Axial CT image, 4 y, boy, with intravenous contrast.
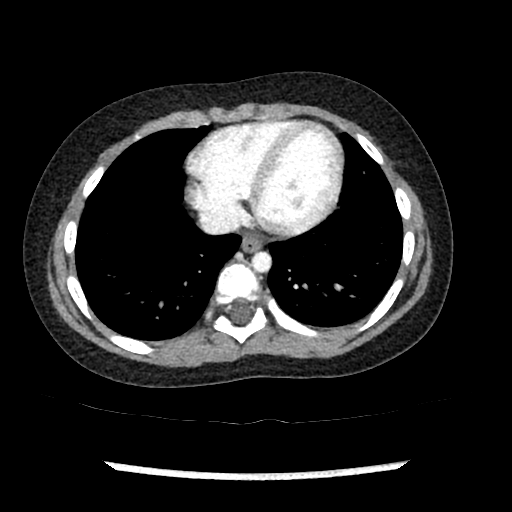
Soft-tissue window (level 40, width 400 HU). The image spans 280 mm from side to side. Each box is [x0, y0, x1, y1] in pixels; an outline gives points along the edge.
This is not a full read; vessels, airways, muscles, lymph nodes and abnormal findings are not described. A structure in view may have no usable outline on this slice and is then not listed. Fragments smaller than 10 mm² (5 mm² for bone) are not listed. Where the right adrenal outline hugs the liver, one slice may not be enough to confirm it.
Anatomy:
Right lung at outline 201,126 209,129 185,154 179,167 183,183 182,197 177,203 203,234 236,234 240,238 239,245 219,268 213,290 190,327 163,339 125,335 108,326 94,312 78,276 76,240 86,201 112,163 133,144 162,130. The heart is at outline 292,119 322,124 334,134 341,146 341,182 331,212 314,226 292,236 226,228 208,222 191,196 185,168 188,154 204,138 224,126. Vertebral canal: [230, 300, 252, 322]. Esophagus at [242, 237, 260, 252]. The left lung is at outline 344,134 350,136 379,167 391,189 401,219 401,256 389,286 365,314 340,325 313,325 293,317 274,296 268,284 268,276 274,266 270,245 305,234 315,236 342,208 346,185 with a hole 295,281 304,281 310,290 295,290 291,286 with a hole 333,281 346,287 340,294 331,286. The bone is at [64, 221, 76, 252]; outline 69,277 75,278 78,282 86,301 87,310 90,316 89,317 82,312 69,292 67,287 67,280; [83, 167, 103, 195]; outline 113,336 121,336 139,341 150,348 151,351 143,354 129,351 113,342 111,339; outline 258,308 262,310 266,320 264,326 251,333 242,342 240,342 233,336 220,331 214,327 216,320 221,316 224,317 233,327 245,327 251,322; [217, 264, 257, 302]; outline 270,300 273,300 276,306 284,314 299,324 315,332 315,335 309,336 300,334 280,325 269,308 268,304; [358, 134, 382, 163]; outline 398,280 401,280 402,285 395,299 386,312 368,327 360,329 369,320 390,288; [395, 188, 410, 218]; [403, 232, 414, 264]. Body surface (skin) at outline 296,71 334,74 368,87 405,118 426,149 445,194 453,240 447,293 427,332 407,350 380,365 336,377 254,377 200,386 145,387 108,379 75,361 55,341 40,319 28,291 23,265 24,229 32,196 61,143 96,111 138,92 177,84 231,82.